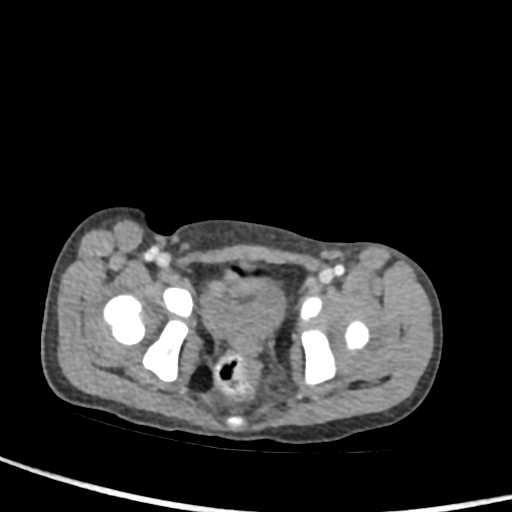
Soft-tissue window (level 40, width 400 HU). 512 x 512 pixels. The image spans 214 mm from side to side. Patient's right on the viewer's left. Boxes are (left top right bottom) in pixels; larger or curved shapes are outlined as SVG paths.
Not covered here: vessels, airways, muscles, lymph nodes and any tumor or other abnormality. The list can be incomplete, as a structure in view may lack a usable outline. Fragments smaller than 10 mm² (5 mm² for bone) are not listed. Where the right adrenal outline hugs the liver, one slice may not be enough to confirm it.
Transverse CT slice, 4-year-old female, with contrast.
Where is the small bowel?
At (200 260 273 303).
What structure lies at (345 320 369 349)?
Head of the left femur.
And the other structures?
Head of the right femur: (103 294 145 345)
Bladder: outline M269 284L278 286L287 300V310L283 322L273 333L258 338L225 340L211 334L204 326L198 312L199 297L202 292L215 294L229 304L240 305L251 302Z
Rectum: (212 352 261 403)
Uterus with cervix: (228 339 265 357)
Remaining bones: outline M172 320L182 322L187 327V333L179 347L176 377L171 381H165L144 366L143 357L148 349L159 339L165 327Z; (163 288 192 316); (228 418 241 425); (301 297 321 320); (302 330 335 384)
Body surface (skin): outline M112 207L138 211L147 225L164 237L194 222L229 219L266 224L321 240L377 243L401 252L426 274L441 311V355L427 394L410 413L394 423L314 445L228 442L163 431L68 403L51 388L42 368L40 338L48 283L57 257L72 232L92 214Z